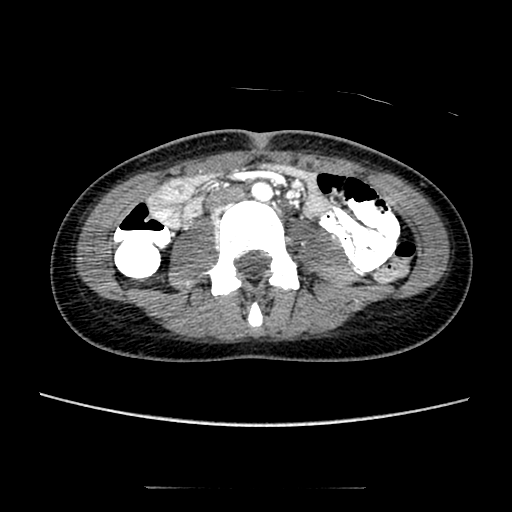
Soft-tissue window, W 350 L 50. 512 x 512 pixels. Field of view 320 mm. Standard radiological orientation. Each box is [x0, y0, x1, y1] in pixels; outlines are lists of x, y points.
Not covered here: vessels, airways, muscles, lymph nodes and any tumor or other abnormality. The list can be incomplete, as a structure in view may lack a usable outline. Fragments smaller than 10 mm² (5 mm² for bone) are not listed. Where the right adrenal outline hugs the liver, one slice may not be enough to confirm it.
Pediatric CT, axial slice, 15-year-old girl, IV and oral contrast given.
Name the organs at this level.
Small intestine and large intestine.
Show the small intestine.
Outline 213,172 222,173 195,190 194,194 201,201 202,211 198,217 185,226 180,228 173,227 152,211 149,200 150,195 164,182 176,176; outline 262,163 340,174 370,184 389,205 399,228 390,254 370,269 362,270 355,266 339,237 304,213 307,184 291,175 262,169 259,167.
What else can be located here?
- Large intestine: outline 140,200 145,202 148,212 152,216 167,225 170,241 166,245 159,246 161,261 153,274 145,278 132,278 122,275 116,270 112,260 112,249 118,224; outline 401,239 406,239 416,244 416,256 409,268 406,277 400,280 394,280 384,283 379,283 373,280 370,276 370,272 380,267 392,255
- Bones: outline 239,202 265,204 276,214 283,229 285,249 295,265 297,288 285,289 273,285 270,282 271,257 263,250 250,249 233,261 240,285 226,294 215,295 212,292 209,271 219,257 221,220 224,214; [248, 304, 261, 325]
- Skin surface: outline 228,128 259,132 307,130 338,136 386,154 434,184 459,214 472,251 469,288 448,324 413,349 363,361 228,359 179,363 125,357 104,351 84,340 60,313 50,281 54,240 74,202 99,177 137,154 184,136